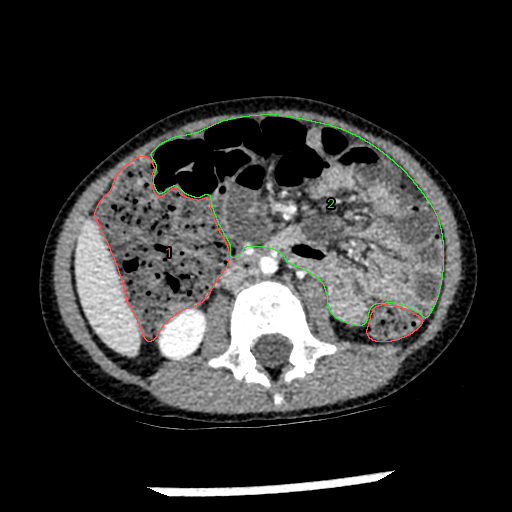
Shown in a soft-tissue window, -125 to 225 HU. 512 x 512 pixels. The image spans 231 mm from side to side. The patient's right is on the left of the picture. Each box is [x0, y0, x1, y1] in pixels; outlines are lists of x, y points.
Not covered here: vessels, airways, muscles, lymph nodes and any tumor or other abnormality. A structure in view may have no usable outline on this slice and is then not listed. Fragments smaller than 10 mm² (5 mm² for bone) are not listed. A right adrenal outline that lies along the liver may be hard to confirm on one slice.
Pediatric CT, axial slice, 4-year-old male, IV contrast given.
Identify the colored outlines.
1: large bowel
2: small bowel
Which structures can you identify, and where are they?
[{"structure": "liver", "location": ["outline 88,220 94,221 99,228 119,279 125,303 137,324 140,346 135,356 124,355 108,346 96,332 82,307 76,286 75,252 82,226"], "area": "area 10.2 cm²"},
{"structure": "small bowel", "location": ["outline 260,114 292,116 346,130 378,148 413,180 433,207 443,240 441,284 427,317 404,305 386,302 374,304 362,325 342,321 330,312 320,280 287,262 278,251 263,246 247,246 239,255 231,257 230,245 218,224 209,195 194,197 174,185 162,193 156,191 153,184 156,165 150,154 159,144 222,120"], "area": "area 75.1 cm²"},
{"structure": "large bowel", "location": ["outline 138,156 146,156 154,166 151,183 157,195 176,188 187,197 209,199 211,212 229,252 227,266 206,298 171,317 151,341 144,338 126,300 114,258 94,215 116,174", "outline 381,304 405,308 418,315 423,321 421,325 412,333 399,339 391,341 372,340 368,337 366,329 372,309"], "area": "area 32.6 cm²"},
{"structure": "right kidney", "location": ["outline 191,309 199,310 205,316 205,329 199,345 190,355 184,358 174,359 164,356 158,348 160,334 173,318 182,312"], "area": "area 3.6 cm²"},
{"structure": "bone", "location": ["outline 259,283 285,286 299,301 310,334 319,342 335,347 332,353 325,353 315,359 312,371 287,381 286,374 295,367 289,360 293,349 291,340 279,332 258,335 252,340 249,350 256,361 254,368 266,377 268,386 248,382 244,376 237,379 231,368 225,365 215,367 209,363 229,349 232,312 238,294", "[275, 396, 281, 403]"]},
{"structure": "body surface (skin)", "location": ["outline 252,97 305,98 341,108 394,134 427,159 454,192 471,230 477,266 471,306 452,341 426,369 396,392 368,405 316,417 241,423 194,422 132,411 81,380 63,360 50,338 42,315 39,291 40,266 49,231 77,185 108,155 142,130 187,108"]}]